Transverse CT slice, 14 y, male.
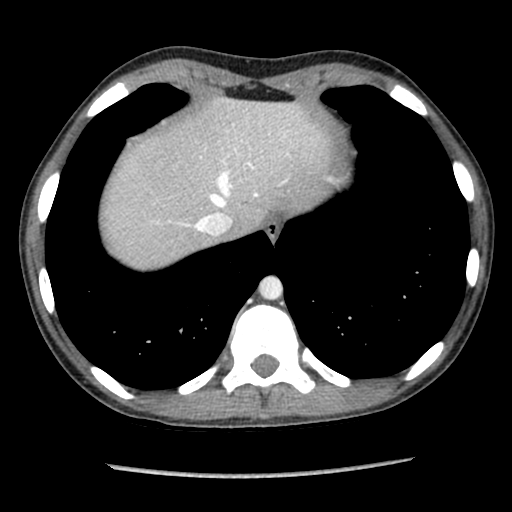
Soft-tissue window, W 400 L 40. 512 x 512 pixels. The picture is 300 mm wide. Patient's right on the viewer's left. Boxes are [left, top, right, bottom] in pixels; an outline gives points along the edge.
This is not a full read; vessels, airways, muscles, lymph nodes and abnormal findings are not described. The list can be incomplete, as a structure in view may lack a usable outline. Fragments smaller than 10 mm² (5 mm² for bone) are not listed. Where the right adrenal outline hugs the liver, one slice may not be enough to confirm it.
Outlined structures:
[{"structure": "right lung", "location": ["outline 148,84 167,84 186,98 177,108 124,139 101,186 95,208 95,230 105,255 118,266 145,275 168,270 195,254 257,232 262,232 273,248 273,270 258,281 237,310 227,338 213,362 183,383 157,389 134,387 119,381 76,346 60,320 46,266 48,217 72,149 98,114"]},
{"structure": "liver", "location": ["outline 219,96 253,102 294,102 305,106 327,133 335,149 330,193 322,202 298,212 271,211 256,229 200,248 163,267 141,270 125,265 108,249 100,230 102,201 114,172 140,141 190,118"]},
{"structure": "vertebral canal", "location": ["outline 262,353 272,354 280,361 278,368 268,377 265,378 259,376 249,367 251,361 256,356"]},
{"structure": "esophagus", "location": ["[265, 219, 277, 234]"]},
{"structure": "left lung", "location": ["outline 353,86 370,86 382,91 418,115 431,129 449,161 465,202 469,234 463,296 446,331 406,367 373,377 350,377 314,354 300,336 286,303 284,284 276,273 276,243 286,225 358,190 360,152 352,132 354,123 322,99 328,90"]},
{"structure": "bone", "location": ["outline 56,173 58,175 58,180 53,200 46,217 43,220 41,220 38,215 39,197 46,181", "outline 43,269 46,272 49,279 49,284 53,297 53,306 51,311 47,309 42,299 39,287 39,276 40,272", "outline 118,83 123,84 127,90 127,94 103,108 97,113 89,115 88,111 92,104 103,93", "outline 92,368 98,368 105,372 132,397 121,397 108,389 95,377 92,373", "outline 211,369 214,371 211,377 202,386 188,394 183,394 180,392 181,386", "outline 259,305 276,308 288,317 297,342 298,365 314,384 309,391 303,393 284,381 264,386 243,383 229,392 225,387 223,380 234,364 231,342 235,323 246,311 with a hole 261,353 270,354 279,361 277,369 266,378 260,377 250,367 253,359", "outline 305,349 307,349 315,358 325,366 347,378 348,384 342,387 325,379 316,369 302,358 302,354", "outline 395,86 399,86 414,95 423,104 426,112 424,114 419,113 394,98 391,95 391,92", "outline 438,343 441,343 442,345 442,349 439,355 420,373 411,379 407,379 406,378 412,367 430,348", "outline 455,163 461,164 471,178 473,186 473,197 470,200 465,197 458,185 454,173", "outline 472,250 475,250 477,252 479,260 477,277 473,285 469,282 466,276 468,256"]},
{"structure": "body surface (skin)", "location": ["outline 168,46 192,46 262,58 318,50 350,50 369,54 407,75 456,129 477,160 489,188 494,218 493,256 487,290 475,324 458,355 430,384 394,407 360,417 290,427 215,429 177,427 122,415 85,391 61,366 38,328 22,276 18,233 26,190 49,147 94,88 132,58"]}]